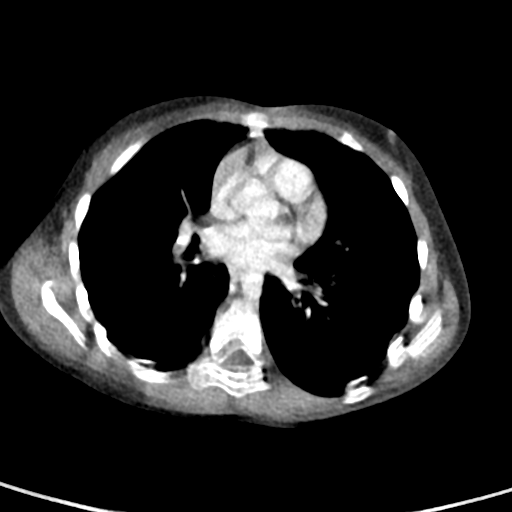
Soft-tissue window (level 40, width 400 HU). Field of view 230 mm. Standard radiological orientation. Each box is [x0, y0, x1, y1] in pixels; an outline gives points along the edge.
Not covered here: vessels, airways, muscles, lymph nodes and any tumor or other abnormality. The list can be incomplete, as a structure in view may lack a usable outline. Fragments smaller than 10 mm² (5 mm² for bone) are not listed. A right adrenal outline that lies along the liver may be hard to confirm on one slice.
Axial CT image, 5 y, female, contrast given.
On this slice:
Right lung at outline 196,122 229,124 242,128 244,133 217,163 211,178 209,205 204,211 194,212 184,191 180,190 186,212 177,225 177,234 171,245 170,267 179,269 180,288 191,266 202,267 211,276 223,268 227,289 198,342 168,367 161,367 155,359 127,352 108,337 106,327 90,304 82,278 78,236 92,199 105,184 152,140 169,130; [187, 239, 197, 257]. Left lung: outline 270,132 322,134 368,158 386,176 405,208 415,234 419,277 407,304 405,321 391,335 384,353 369,370 356,371 338,387 303,385 289,377 279,366 264,333 260,306 266,283 271,279 287,292 291,307 302,312 306,324 312,318 312,301 328,321 332,319 322,277 313,270 308,272 296,265 326,231 331,212 328,194 309,165 280,151 268,140. Thymus: outline 243,147 245,148 245,150 230,175 219,189 216,192 212,193 214,176 220,162 230,154. Esophagus: [234, 285, 259, 299]. Nipple region of the left breast at [388, 129, 399, 154]. Skeleton: outline 47,281 52,282 49,288 52,291 56,302 73,321 81,333 83,337 81,340 83,344 82,345 76,340 66,326 60,320 49,313 45,308 41,296 41,288; [69, 242, 78, 280]; [75, 194, 89, 228]; [76, 283, 91, 320]; [94, 323, 113, 355]; [111, 144, 139, 171]; [129, 361, 165, 382]; outline 232,307 257,317 261,336 260,351 254,355 255,359 261,363 259,366 261,376 257,380 267,386 264,389 246,392 239,396 229,393 218,385 202,386 200,384 202,377 199,371 195,367 190,370 192,366 198,366 206,359 209,362 218,362 212,357 210,343 217,321 with a hole 235,337 242,341 242,347 255,361 249,373 252,376 248,380 245,378 247,375 245,373 229,372 217,365 223,359 218,359 214,354 231,338; [246, 114, 267, 129]; [341, 133, 361, 149]; [346, 387, 369, 402]; outline 436,313 439,315 440,318 440,329 435,338 426,346 421,353 415,356 412,356 405,352 405,355 401,362 398,365 393,366 390,363 388,356 388,349 390,345 400,337 400,345 403,348 405,349 410,346; [392, 176, 408, 204]; [409, 295, 422, 321]; [418, 241, 428, 268]. The outer skin contour is at outline 190,95 228,96 261,104 338,106 385,125 409,147 443,212 463,265 469,292 469,324 465,337 449,362 424,386 383,407 303,428 183,419 139,409 95,391 47,363 1,322 1,254 41,213 93,134 124,110.